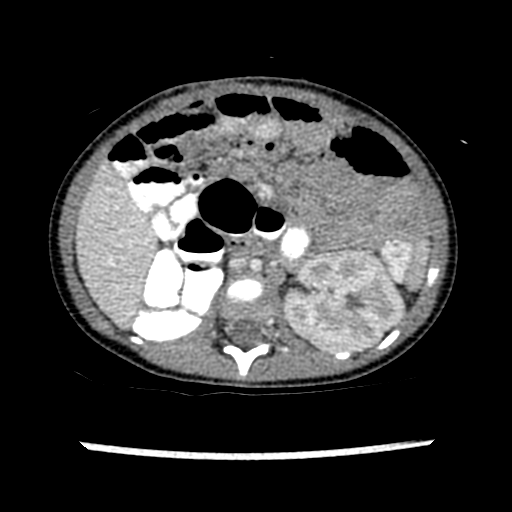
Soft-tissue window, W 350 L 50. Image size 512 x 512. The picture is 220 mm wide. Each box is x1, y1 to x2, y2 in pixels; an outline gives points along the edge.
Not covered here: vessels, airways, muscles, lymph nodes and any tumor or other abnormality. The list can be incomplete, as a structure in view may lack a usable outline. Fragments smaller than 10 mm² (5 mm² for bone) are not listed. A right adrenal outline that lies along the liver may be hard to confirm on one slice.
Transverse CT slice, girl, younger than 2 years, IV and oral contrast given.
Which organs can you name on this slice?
Liver, small intestine, duodenum, spinal canal, left kidney, large intestine and spleen.
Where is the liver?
Outline [100, 166, 113, 170, 157, 238, 156, 251, 145, 272, 137, 309, 131, 322, 124, 327, 116, 324, 91, 296, 78, 260, 78, 214]; about 15.8 cm² on this slice.
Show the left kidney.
Outline [347, 251, 368, 251, 381, 262, 403, 300, 404, 314, 376, 343, 362, 351, 326, 352, 291, 326, 284, 312, 284, 297, 297, 290, 291, 283, 307, 261, 318, 255]; about 17.2 cm² on this slice.
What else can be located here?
Small intestine: outline [231, 93, 266, 93, 319, 104, 360, 121, 388, 140, 409, 166, 421, 191, 424, 233, 417, 240, 394, 240, 374, 250, 323, 252, 297, 269, 275, 259, 259, 257, 274, 251, 265, 237, 229, 237, 224, 241, 224, 247, 231, 258, 205, 320, 194, 331, 175, 339, 147, 339, 133, 332, 131, 324, 142, 297, 147, 272, 158, 251, 158, 238, 134, 203, 125, 183, 108, 164, 106, 154, 128, 133, 162, 113]; about 85.2 cm² on this slice
Duodenum: x1=225 y1=238 x2=273 y2=257; about 1.6 cm² on this slice
Spinal canal: x1=230 y1=318 x2=259 y2=349
Large intestine: x1=378 y1=239 x2=411 y2=281; about 1.9 cm² on this slice
Spleen: x1=404 y1=239 x2=429 y2=293; about 1.7 cm² on this slice
Skeleton: outline [261, 344, 265, 344, 267, 346, 267, 351, 264, 354, 257, 355, 251, 361, 244, 375, 240, 374, 238, 364, 234, 357, 230, 353, 224, 351, 225, 347, 233, 346, 243, 352, 248, 352]; x1=229 y1=279 x2=260 y2=299; x1=336 y1=353 x2=349 y2=359; x1=379 y1=331 x2=398 y2=348; x1=428 y1=268 x2=437 y2=283
Outer skin contour: outline [246, 76, 299, 76, 367, 104, 392, 122, 425, 155, 449, 196, 457, 230, 457, 265, 447, 300, 433, 324, 414, 345, 384, 367, 358, 379, 313, 387, 242, 389, 159, 377, 121, 359, 91, 339, 72, 318, 56, 288, 48, 253, 50, 214, 58, 189, 80, 153, 117, 118, 161, 90, 188, 82]